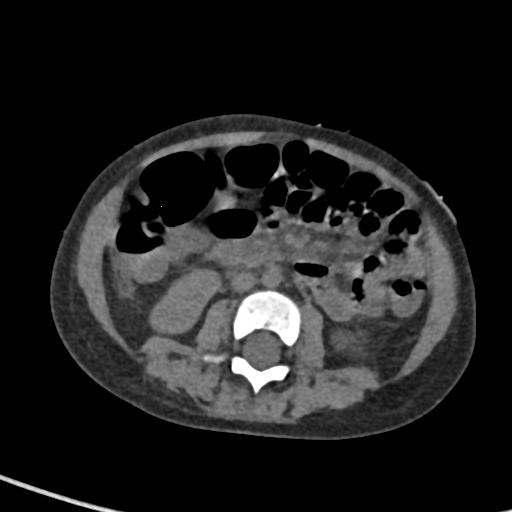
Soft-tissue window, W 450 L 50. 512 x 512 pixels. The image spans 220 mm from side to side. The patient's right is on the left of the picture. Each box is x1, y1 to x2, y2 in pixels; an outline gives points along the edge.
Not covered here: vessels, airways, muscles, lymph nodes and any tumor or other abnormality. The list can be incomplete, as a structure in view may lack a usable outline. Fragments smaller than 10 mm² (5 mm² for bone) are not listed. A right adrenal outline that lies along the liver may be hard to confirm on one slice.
Pediatric CT, axial slice, girl aged 3.
On this slice:
Large intestine at outline [155, 221, 169, 228, 200, 224, 210, 233, 211, 242, 206, 249, 187, 255, 179, 267, 170, 269, 162, 279, 137, 282, 130, 279, 118, 265, 112, 251, 113, 234, 118, 226, 143, 230, 148, 223]; outline [292, 139, 303, 140, 352, 166, 373, 173, 380, 179, 381, 185, 366, 201, 354, 201, 345, 189, 320, 188, 305, 170, 292, 175, 281, 164, 261, 190, 241, 190, 234, 206, 216, 211, 211, 209, 215, 187, 202, 157, 205, 150, 268, 141, 276, 144, 281, 154, 284, 144]; outline [410, 277, 424, 280, 427, 283, 427, 290, 418, 309, 412, 315, 408, 317, 396, 317, 392, 312, 390, 306, 387, 282, 399, 278]. Small intestine: outline [179, 151, 195, 152, 203, 162, 213, 185, 208, 202, 213, 213, 236, 207, 241, 192, 261, 192, 280, 170, 290, 176, 305, 172, 316, 188, 343, 190, 351, 201, 359, 204, 369, 201, 382, 187, 396, 188, 413, 202, 421, 216, 428, 244, 429, 275, 426, 278, 400, 276, 388, 279, 385, 289, 389, 308, 381, 317, 365, 315, 337, 322, 317, 302, 290, 262, 279, 254, 253, 252, 211, 259, 204, 254, 213, 237, 202, 222, 166, 225, 153, 219, 142, 228, 119, 224, 120, 202, 130, 178, 148, 162]. Right kidney: outline [196, 268, 210, 268, 217, 271, 221, 277, 220, 289, 205, 303, 199, 319, 188, 332, 177, 335, 156, 332, 149, 322, 150, 312, 175, 280, 185, 272]. The duodenum is at x1=223 y1=254 x2=275 y2=267. Spinal canal: outline [258, 332, 266, 332, 272, 334, 277, 339, 280, 346, 279, 359, 275, 364, 265, 369, 255, 368, 247, 361, 243, 355, 243, 346, 245, 341, 251, 335]. Left kidney: outline [332, 327, 340, 327, 345, 329, 361, 329, 368, 331, 369, 334, 364, 346, 357, 353, 351, 356, 342, 357, 335, 353, 330, 345, 328, 333, 330, 328]. Bones at outline [235, 357, 242, 358, 258, 371, 263, 371, 274, 366, 285, 366, 287, 368, 287, 371, 282, 379, 269, 380, 256, 391, 251, 382, 243, 374, 236, 373, 232, 370, 232, 360]; outline [259, 292, 275, 292, 280, 294, 287, 298, 297, 309, 299, 314, 298, 333, 290, 345, 284, 342, 277, 332, 263, 327, 254, 328, 245, 335, 236, 338, 234, 334, 234, 322, 238, 310, 246, 298]. Skin surface at outline [224, 114, 267, 115, 357, 136, 405, 164, 431, 185, 448, 205, 457, 222, 471, 267, 475, 291, 475, 339, 463, 373, 445, 397, 428, 412, 395, 429, 346, 439, 294, 439, 199, 429, 161, 419, 124, 401, 92, 379, 71, 356, 54, 323, 50, 284, 60, 239, 82, 195, 105, 167, 144, 140, 180, 124].